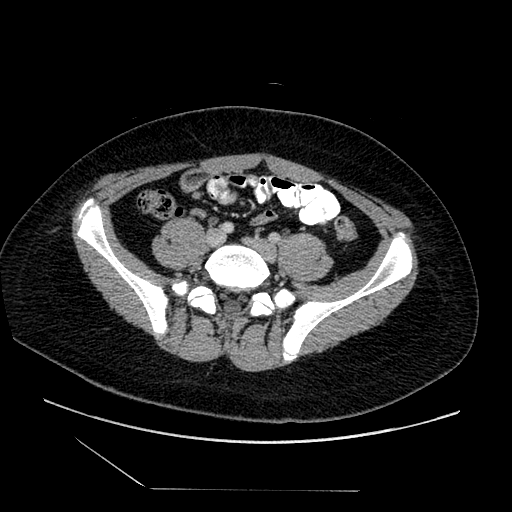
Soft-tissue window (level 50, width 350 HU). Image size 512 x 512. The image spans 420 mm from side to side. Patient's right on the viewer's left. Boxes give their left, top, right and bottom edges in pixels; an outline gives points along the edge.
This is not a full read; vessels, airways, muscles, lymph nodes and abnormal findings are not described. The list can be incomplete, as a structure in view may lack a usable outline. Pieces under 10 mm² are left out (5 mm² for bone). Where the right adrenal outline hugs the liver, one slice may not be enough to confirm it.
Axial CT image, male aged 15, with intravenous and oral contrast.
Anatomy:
| Organ or tissue | Where |
|---|---|
| Large intestine | left=136, top=188, right=185, bottom=221; left=334, top=215, right=358, bottom=242 |
| Small intestine | outline (192, 168) (227, 174) (273, 175) (296, 183) (320, 184) (333, 194) (340, 210) (325, 223) (309, 225) (298, 218) (294, 207) (286, 207) (274, 196) (265, 203) (257, 201) (251, 186) (239, 190) (229, 203) (218, 203) (206, 193) (203, 185) (189, 193) (180, 190) (178, 181) (181, 175) |
| Skeleton | outline (90, 199) (92, 203) (85, 208) (81, 215) (83, 217) (90, 208) (97, 206) (101, 214) (105, 238) (117, 260) (134, 275) (159, 287) (166, 298) (164, 308) (166, 326) (162, 333) (154, 331) (148, 312) (135, 290) (103, 255) (77, 234) (82, 222) (79, 216) (81, 210) (84, 204); left=172, top=282, right=186, bottom=294; left=188, top=286, right=215, bottom=313; left=205, top=246, right=269, bottom=288; left=251, top=292, right=274, bottom=315; left=274, top=289, right=294, bottom=307; outline (400, 233) (403, 234) (402, 239) (407, 244) (411, 254) (409, 272) (394, 282) (332, 311) (307, 333) (295, 357) (290, 360) (285, 359) (283, 343) (295, 321) (296, 311) (308, 302) (335, 302) (344, 300) (356, 293) (373, 277) (392, 241) |
| Outer skin contour | outline (214, 106) (287, 110) (346, 124) (389, 148) (428, 184) (455, 224) (477, 287) (479, 309) (475, 336) (469, 351) (456, 367) (414, 395) (360, 417) (331, 423) (271, 425) (185, 413) (121, 397) (87, 383) (16, 339) (1, 290) (0, 248) (22, 215) (64, 171) (107, 140) (155, 118) |